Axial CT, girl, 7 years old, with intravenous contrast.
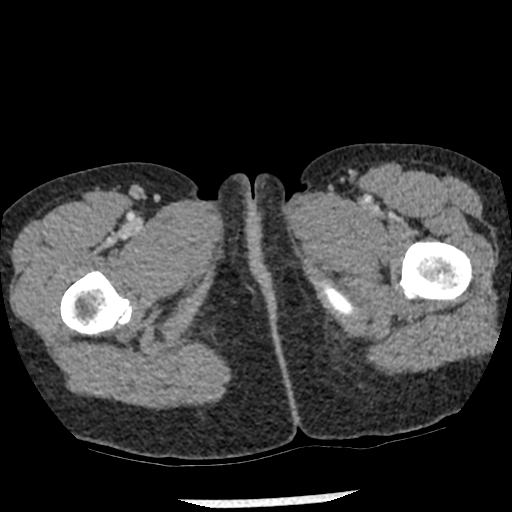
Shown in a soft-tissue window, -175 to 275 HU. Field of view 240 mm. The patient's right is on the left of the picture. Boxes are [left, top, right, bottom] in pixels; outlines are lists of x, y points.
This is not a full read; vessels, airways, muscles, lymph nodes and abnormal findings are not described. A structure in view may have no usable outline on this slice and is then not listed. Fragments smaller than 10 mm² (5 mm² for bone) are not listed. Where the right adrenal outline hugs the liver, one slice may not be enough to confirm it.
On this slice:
- Right proximal femur: outline 94,271 100,272 116,294 129,302 130,316 125,323 116,323 101,331 85,333 73,329 63,320 61,301 68,288
- Left proximal femur: outline 415,243 444,243 453,246 465,255 470,263 471,274 467,286 459,295 443,299 422,296 406,297 401,285 402,266 407,250
- Other bones: [325, 287, 351, 313]
- Skin surface: outline 368,143 424,144 466,156 493,174 510,210 510,302 479,378 454,412 432,425 406,433 337,441 299,438 269,451 215,460 135,455 84,440 68,428 32,378 1,302 1,216 18,199 61,176 126,162 170,168 205,191 211,191 238,175 267,175 293,183 323,154 344,146